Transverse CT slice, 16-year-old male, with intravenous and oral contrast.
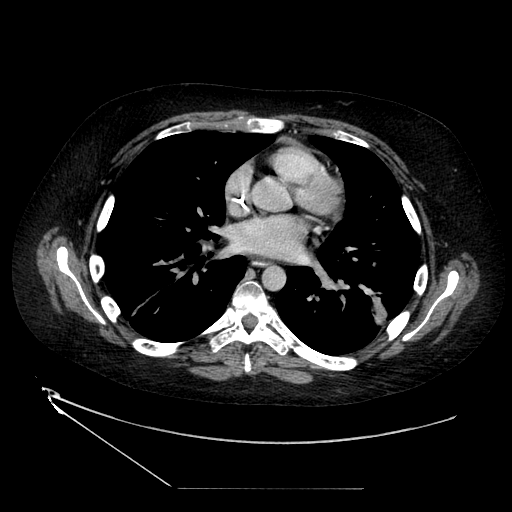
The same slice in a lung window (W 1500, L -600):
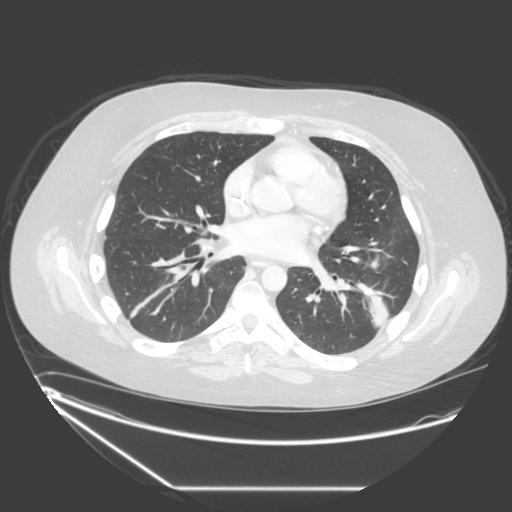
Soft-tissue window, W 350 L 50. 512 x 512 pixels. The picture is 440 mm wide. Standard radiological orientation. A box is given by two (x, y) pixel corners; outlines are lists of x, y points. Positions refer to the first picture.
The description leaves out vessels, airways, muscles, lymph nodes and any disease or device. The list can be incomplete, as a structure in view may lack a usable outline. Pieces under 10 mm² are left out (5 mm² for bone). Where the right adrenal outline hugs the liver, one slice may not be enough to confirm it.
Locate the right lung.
Outline (197, 130) (223, 134) (269, 134) (273, 139) (228, 175) (223, 185) (223, 222) (220, 225) (208, 224) (202, 232) (211, 233) (213, 237) (200, 237) (195, 241) (199, 245) (198, 254) (204, 261) (199, 270) (190, 273) (194, 286) (198, 284) (200, 274) (208, 270) (209, 264) (233, 256) (242, 256) (245, 260) (243, 276) (233, 288) (223, 312) (188, 339) (158, 341) (131, 325) (108, 284) (102, 252) (104, 230) (114, 209) (118, 183) (132, 162) (158, 140) with a hole (197, 205) (209, 215) (201, 218) (195, 211) with a hole (152, 215) (167, 219) (158, 221) (152, 218) with a hole (187, 225) (192, 228) (190, 232) (184, 229) with a hole (182, 252) (183, 262) (194, 265) (175, 283) (167, 266) (151, 264) (160, 258) (171, 259) with a hole (161, 287) (163, 289) (156, 296) (130, 316) (137, 304).
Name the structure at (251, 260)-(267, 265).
Esophagus.
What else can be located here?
- Heart: outline (282, 138) (299, 142) (328, 157) (341, 174) (345, 189) (345, 208) (338, 224) (312, 251) (287, 261) (239, 253) (226, 243) (224, 236) (227, 179) (245, 162)
- Vertebral canal: outline (246, 315) (251, 315) (253, 317) (258, 318) (254, 326) (247, 327) (243, 324) (242, 318)
- Left lung: outline (312, 136) (360, 146) (385, 165) (397, 185) (403, 213) (419, 245) (411, 294) (396, 315) (389, 315) (382, 300) (385, 295) (382, 291) (361, 281) (355, 285) (369, 300) (369, 313) (377, 332) (362, 347) (346, 353) (323, 353) (305, 343) (284, 322) (276, 306) (276, 297) (285, 286) (288, 269) (292, 266) (310, 268) (319, 280) (320, 289) (337, 294) (342, 313) (347, 308) (346, 296) (342, 292) (354, 288) (340, 277) (334, 279) (318, 258) (318, 249) (346, 216) (347, 199) (346, 183) (338, 164) (310, 140) with a hole (345, 245) (355, 245) (359, 249) (343, 254) with a hole (353, 255) (359, 258) (357, 262) (350, 259) with a hole (376, 258) (378, 265) (373, 268) (370, 264) with a hole (310, 293) (318, 295) (320, 300) (307, 302) (305, 298)
- Bone: outline (61, 246) (66, 248) (68, 251) (68, 267) (70, 271) (79, 282) (89, 304) (101, 316) (105, 322) (104, 323) (100, 322) (84, 303) (75, 282) (68, 275) (60, 271) (57, 265) (56, 251); outline (93, 255) (100, 257) (103, 261) (104, 266) (103, 273) (95, 282) (92, 279) (89, 267) (90, 258); outline (111, 196) (113, 197) (113, 207) (109, 214) (106, 224) (104, 227) (98, 230) (98, 219) (106, 201); outline (106, 296) (111, 298) (119, 308) (119, 313) (116, 316) (115, 321) (112, 321) (106, 315) (101, 305) (102, 298); outline (137, 339) (146, 339) (160, 343) (179, 343) (175, 347) (173, 353) (169, 355) (152, 356) (142, 353) (134, 347) (133, 343); outline (181, 120) (184, 120) (182, 124) (185, 125) (189, 129) (189, 131) (174, 132) (163, 137) (157, 137) (159, 133) (174, 126); outline (240, 286) (244, 292) (253, 291) (256, 295) (261, 291) (267, 304) (283, 324) (305, 345) (327, 356) (351, 358) (355, 362) (354, 366) (347, 370) (328, 369) (303, 358) (292, 347) (281, 355) (261, 340) (252, 340) (249, 343) (234, 340) (217, 351) (213, 351) (211, 340) (226, 328) (204, 332) (229, 308) (236, 310) (232, 301) with a hole (249, 309) (258, 318) (257, 325) (250, 333) (241, 323) (241, 318); outline (246, 282) (255, 282) (261, 289) (252, 283) (247, 283) (243, 285); (244, 355)-(250, 372); outline (251, 118) (279, 120) (282, 122) (282, 126) (277, 131) (274, 132) (251, 131) (247, 123) (247, 121); outline (334, 130) (352, 134) (357, 138) (363, 140) (367, 144) (367, 146) (343, 139) (337, 139) (330, 135); outline (403, 312) (407, 312) (409, 314) (408, 320) (402, 330) (391, 340) (389, 338) (387, 327) (394, 318); outline (403, 197) (406, 197) (408, 199) (417, 216) (420, 227) (419, 232) (412, 226) (404, 210) (402, 204); outline (452, 270) (457, 272) (459, 277) (458, 283) (453, 292) (440, 300) (433, 309) (426, 322) (409, 339) (404, 340) (402, 338) (407, 333) (414, 330) (424, 320) (433, 303) (444, 291) (447, 285) (447, 275); outline (424, 265) (427, 269) (427, 280) (424, 290) (421, 294) (419, 294) (414, 288) (414, 280) (418, 270)
- Body surface (skin): outline (182, 82) (264, 90) (354, 92) (404, 104) (444, 124) (471, 160) (497, 219) (503, 241) (503, 304) (495, 323) (477, 347) (451, 369) (406, 391) (349, 405) (297, 407) (207, 403) (134, 389) (62, 357) (39, 341) (20, 316) (12, 290) (14, 237) (30, 197) (62, 146) (95, 109) (129, 92)